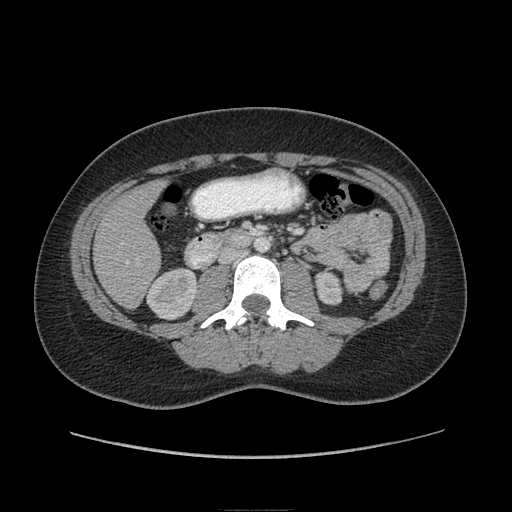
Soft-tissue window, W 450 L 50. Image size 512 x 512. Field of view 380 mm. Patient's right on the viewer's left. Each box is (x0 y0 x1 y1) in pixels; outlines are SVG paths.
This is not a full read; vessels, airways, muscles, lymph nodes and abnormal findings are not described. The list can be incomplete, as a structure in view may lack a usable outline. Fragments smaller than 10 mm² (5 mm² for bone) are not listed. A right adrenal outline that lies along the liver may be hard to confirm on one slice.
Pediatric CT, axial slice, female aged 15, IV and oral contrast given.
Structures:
[{"structure": "liver", "location": ["outline M157 181L169 182L146 213L144 221L159 246L160 267L139 305L135 309H127L107 293L96 274L94 240L104 214L115 200Z"]},
{"structure": "gallbladder", "location": ["(163 203 173 216)"]},
{"structure": "stomach", "location": ["outline M273 166L295 173L305 188V198L295 211L286 214L247 215L216 221H204L191 212L188 200L191 192L198 186L219 178L248 175Z"]},
{"structure": "duodenum", "location": ["outline M229 231L247 232L251 237L250 245L244 248L230 245L224 246L210 264L201 270L193 269L186 263L184 257L185 249L188 242L192 238L202 234H217Z"]},
{"structure": "small bowel", "location": ["outline M374 209L385 210L393 217L388 246L389 272L374 278L363 293L351 294L344 274L339 269L320 264L317 254L310 247H306L298 255L291 251V246L310 227L335 222L347 214L368 213Z"]},
{"structure": "large bowel", "location": ["(150 215 169 235)", "(164 183 182 203)", "(164 243 181 263)", "(307 172 378 220)", "(369 279 388 300)"]},
{"structure": "right kidney", "location": ["(147 268 196 318)"]},
{"structure": "left kidney", "location": ["(315 272 341 304)"]},
{"structure": "bone", "location": ["outline M252 256L265 258L274 264L280 273L281 303L286 309L311 321L313 325L293 319L286 321L284 329L272 325L268 321L269 316L266 313L270 307L269 299L260 293L253 292L241 301V306L246 313L242 316L245 320L240 324L236 322L227 329L226 321L219 318L205 327H201L210 316L229 305L234 292V275L237 263Z"]},
{"structure": "body surface (skin)", "location": ["outline M252 106L318 112L359 124L394 144L420 170L451 220L465 271V318L452 353L429 379L411 391L386 401L359 405L327 403L273 389L251 388L178 409H142L87 392L66 378L50 360L40 341L34 315L38 257L59 205L84 169L124 136L177 116Z"]}]